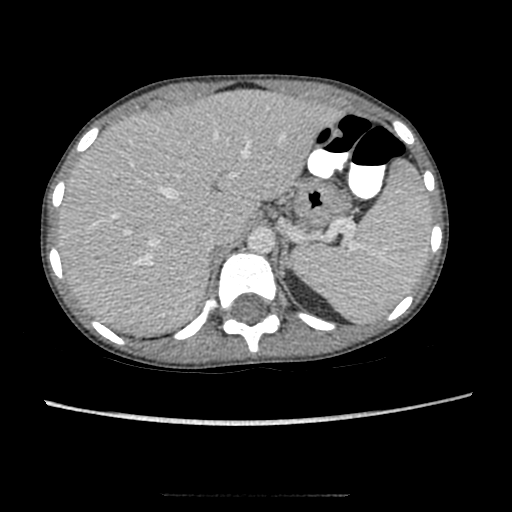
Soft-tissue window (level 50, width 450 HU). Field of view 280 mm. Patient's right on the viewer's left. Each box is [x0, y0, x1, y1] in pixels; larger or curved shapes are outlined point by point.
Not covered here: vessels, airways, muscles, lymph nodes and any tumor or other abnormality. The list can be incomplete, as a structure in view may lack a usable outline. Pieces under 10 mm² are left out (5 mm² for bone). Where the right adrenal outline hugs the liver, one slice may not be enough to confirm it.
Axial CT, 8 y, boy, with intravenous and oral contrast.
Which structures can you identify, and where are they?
- Liver: outline 252,89 309,100 346,115 315,135 289,191 278,198 262,199 241,235 232,244 214,252 203,299 185,324 171,331 145,336 108,326 77,298 63,266 61,208 69,178 78,161 105,127 133,112 217,93
- Vertebral canal: [232, 294, 267, 323]
- Left adrenal: [279, 242, 290, 277]
- Spleen: outline 398,157 415,167 427,192 431,216 427,256 423,270 409,293 380,321 361,325 337,311 293,269 290,253 295,246 311,242 333,246 351,242 356,226 386,186 390,163
- Stomach: [291, 178, 350, 226]
- Large bowel: outline 351,115 380,123 409,151 407,155 393,156 388,161 381,187 369,199 359,199 349,190 347,165 337,175 329,178 314,174 308,164 318,138
- Bone: [49, 249, 62, 277]; [52, 182, 64, 206]; [77, 128, 97, 151]; [92, 321, 123, 344]; outline 209,300 213,300 215,302 208,308 205,315 205,320 199,329 193,335 187,338 178,339 175,335 204,311 205,303; [219, 253, 275, 307]; outline 271,315 276,316 279,321 277,328 273,332 263,332 259,336 256,351 250,350 245,338 240,333 228,333 223,328 224,324 230,319 233,319 240,323 244,323 247,326 254,326; [300, 314, 333, 330]; [388, 296, 412, 319]; [394, 121, 414, 144]; [424, 171, 434, 190]; [430, 226, 441, 251]
- Body surface (skin): outline 216,74 289,74 336,80 383,102 417,131 441,177 447,204 448,239 443,265 429,297 401,327 359,349 322,360 168,371 102,349 66,315 46,278 40,247 44,194 62,155 89,120 130,92 161,80